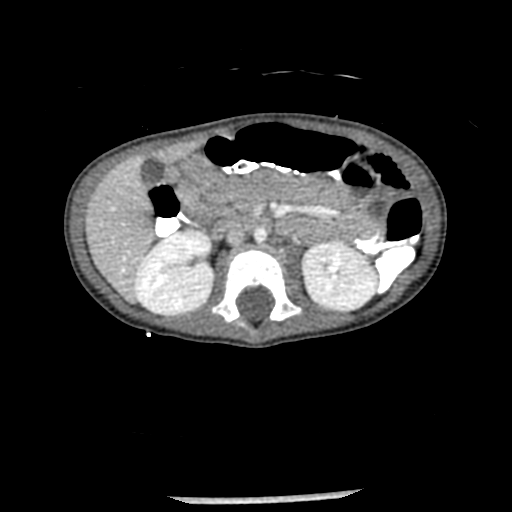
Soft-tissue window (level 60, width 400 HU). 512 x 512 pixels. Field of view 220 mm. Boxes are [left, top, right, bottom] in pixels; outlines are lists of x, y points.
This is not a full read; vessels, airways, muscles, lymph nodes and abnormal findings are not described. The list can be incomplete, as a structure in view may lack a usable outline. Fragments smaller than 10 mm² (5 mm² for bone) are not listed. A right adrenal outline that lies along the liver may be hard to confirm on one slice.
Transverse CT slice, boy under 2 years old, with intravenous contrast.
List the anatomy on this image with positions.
The liver is at outline 195,139 199,140 198,145 173,161 146,155 138,164 151,237 149,246 134,268 132,291 135,302 129,303 99,271 90,256 85,219 92,192 108,171 127,158. Right kidney at outline 184,229 197,230 211,242 210,254 206,259 214,274 211,291 205,304 197,309 175,316 159,315 149,311 138,301 134,288 136,271 159,241. Gallbladder at [139, 156, 166, 186]. Large intestine: [146, 181, 188, 241]; outline 264,120 282,120 305,128 346,135 362,142 370,150 348,159 340,169 338,181 322,174 293,175 269,168 242,174 225,173 202,156 201,147 209,135; outline 411,194 418,197 423,210 423,230 415,248 415,257 388,290 379,294 377,293 378,273 370,260 352,244 352,240 357,236 372,235 388,203 394,198. The small intestine is at outline 374,149 388,153 397,161 413,182 414,191 391,197 374,230 367,235 354,234 348,242 327,239 311,243 320,218 338,215 342,212 339,209 273,199 258,201 246,212 218,215 207,231 198,229 190,223 178,189 166,178 170,165 199,152 209,166 222,174 242,176 270,170 296,177 320,175 338,183 346,163. Duodenum: outline 236,215 252,215 269,219 279,219 292,215 301,216 315,220 316,230 309,241 300,245 287,241 262,227 254,229 232,227 225,232 222,240 215,239 211,236 212,227 217,220. Spinal canal: [236, 285, 274, 318]. Left kidney: outline 329,241 341,242 354,248 370,263 377,275 378,282 374,294 356,309 337,311 321,307 315,304 306,292 302,257 311,246. Bones: outline 250,250 263,252 276,260 281,269 286,297 294,306 300,309 298,313 281,320 271,319 270,314 275,305 275,298 272,292 261,283 247,285 238,293 235,298 235,305 239,315 235,319 227,321 221,314 212,310 224,298 230,263 239,253. The skin surface is at outline 259,111 337,113 342,120 369,126 394,138 416,154 437,181 445,204 445,241 429,280 404,305 374,323 345,333 267,347 238,347 158,335 133,327 109,313 80,282 66,247 64,210 78,175 95,158 129,140.